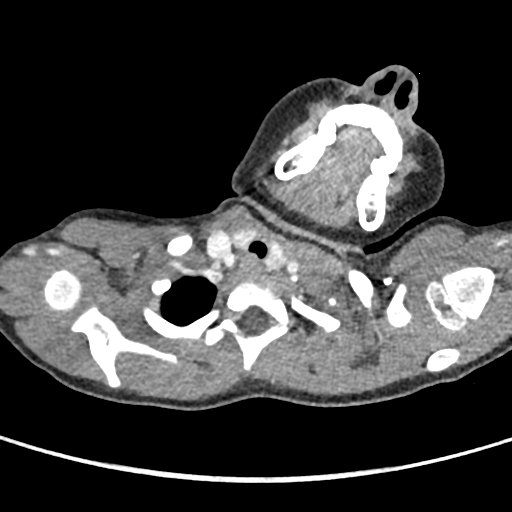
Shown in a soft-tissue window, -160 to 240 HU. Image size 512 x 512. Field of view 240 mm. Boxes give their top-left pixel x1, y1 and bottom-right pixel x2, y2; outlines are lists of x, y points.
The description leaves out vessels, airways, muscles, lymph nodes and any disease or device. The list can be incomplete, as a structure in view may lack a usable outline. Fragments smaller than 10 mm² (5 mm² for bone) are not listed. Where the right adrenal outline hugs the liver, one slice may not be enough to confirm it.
CT, axial slice, 4 y, girl, with contrast.
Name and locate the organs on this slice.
[{"structure": "right lung", "location": ["outline [183, 278, 202, 278, 206, 280, 215, 289, 215, 295, 207, 312, 192, 321, 181, 325, 170, 321, 164, 316, 162, 312, 162, 300, 164, 295]"], "area": "4.1 cm²"},
{"structure": "esophagus", "location": ["x1=240 y1=255 x2=263 y2=273"]},
{"structure": "spinal canal", "location": ["x1=244 y1=311 x2=265 y2=333"]},
{"structure": "bones", "location": ["outline [62, 270, 67, 271, 77, 280, 79, 283, 79, 291, 78, 297, 71, 307, 66, 309, 56, 309, 52, 307, 46, 300, 45, 287, 47, 281, 52, 275]", "outline [93, 307, 110, 320, 125, 339, 146, 345, 159, 352, 173, 355, 176, 359, 175, 362, 148, 353, 127, 350, 119, 351, 114, 359, 115, 374, 119, 380, 119, 384, 116, 386, 110, 385, 104, 371, 91, 354, 88, 337, 83, 332, 72, 329, 75, 322]", "outline [147, 308, 167, 322, 174, 326, 182, 328, 190, 325, 212, 311, 217, 311, 218, 313, 216, 318, 206, 327, 198, 338, 172, 338, 162, 335, 148, 323, 144, 315, 144, 311]", "x1=152 y1=279 x2=170 y2=294", "x1=168 y1=235 x2=191 y2=255", "x1=205 y1=319 x2=237 y2=345", "outline [246, 283, 252, 283, 262, 289, 267, 288, 276, 299, 282, 302, 287, 314, 287, 323, 285, 325, 287, 330, 285, 333, 264, 346, 249, 369, 244, 368, 243, 352, 236, 335, 243, 338, 259, 336, 280, 323, 269, 312, 254, 303, 239, 311, 228, 307, 227, 302, 230, 294, 238, 286]", "outline [361, 103, 383, 110, 393, 120, 402, 140, 401, 159, 388, 174, 384, 216, 373, 230, 361, 226, 356, 204, 361, 185, 372, 173, 372, 160, 386, 154, 369, 127, 337, 124, 335, 140, 325, 147, 316, 164, 307, 173, 295, 175, 288, 180, 282, 180, 275, 174, 275, 165, 280, 156, 305, 139, 309, 132, 316, 134, 321, 119, 329, 110]", "outline [292, 297, 298, 299, 307, 306, 336, 319, 339, 322, 338, 327, 332, 331, 326, 331, 322, 326, 294, 309, 291, 303]", "outline [352, 270, 362, 273, 369, 280, 372, 286, 372, 294, 370, 298, 369, 307, 364, 305, 349, 281, 349, 273]", "outline [401, 284, 405, 287, 402, 304, 411, 316, 409, 321, 405, 325, 397, 327, 392, 325, 388, 320, 387, 309]", "outline [469, 267, 481, 267, 491, 271, 494, 275, 491, 291, 477, 318, 473, 319, 467, 316, 465, 323, 459, 329, 453, 330, 444, 326, 437, 319, 426, 293, 431, 283, 434, 282, 443, 287, 443, 278, 446, 275]", "outline [442, 349, 454, 349, 459, 353, 459, 355, 454, 362, 442, 369, 428, 369, 427, 363, 429, 358, 434, 353]"]},
{"structure": "skin surface", "location": ["outline [392, 71, 402, 72, 409, 78, 416, 115, 441, 151, 444, 164, 441, 209, 449, 216, 473, 224, 510, 220, 510, 354, 455, 381, 388, 401, 319, 407, 257, 398, 210, 409, 175, 410, 115, 403, 75, 391, 1, 338, 1, 250, 43, 232, 76, 212, 92, 208, 116, 208, 163, 216, 208, 210, 225, 197, 236, 167, 260, 123, 286, 93, 319, 78, 359, 81]"]}]